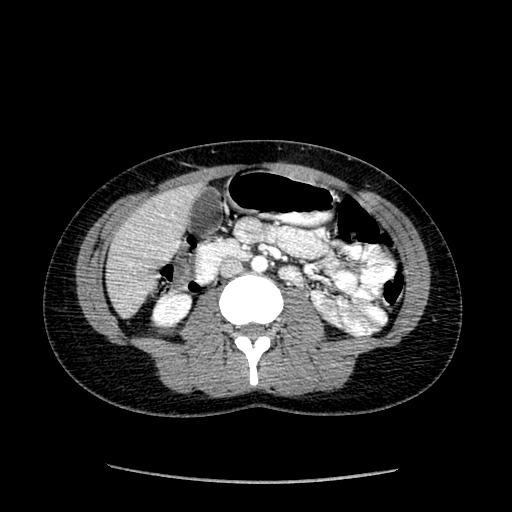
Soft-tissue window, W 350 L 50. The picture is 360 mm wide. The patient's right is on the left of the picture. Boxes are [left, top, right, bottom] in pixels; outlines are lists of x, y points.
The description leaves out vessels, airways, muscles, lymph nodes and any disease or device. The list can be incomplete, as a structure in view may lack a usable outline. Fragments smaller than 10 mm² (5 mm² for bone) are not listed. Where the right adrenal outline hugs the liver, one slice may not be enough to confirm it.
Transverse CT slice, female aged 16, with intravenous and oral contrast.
On this slice:
[{"structure": "liver", "location": ["outline 198,182 203,184 191,201 177,246 155,271 137,310 129,317 121,317 111,302 106,286 108,255 117,232 132,213 152,197 177,186"]},
{"structure": "gallbladder", "location": ["outline 205,186 212,186 219,193 222,204 222,220 219,227 213,233 206,236 199,236 190,230 189,217 196,195"]},
{"structure": "stomach", "location": ["outline 246,170 276,172 325,184 337,197 334,216 321,225 302,227 236,210 226,197 225,187 232,175"]},
{"structure": "duodenum", "location": ["outline 222,238 235,240 242,248 251,252 252,256 247,261 240,260 233,256 223,257 219,263 219,269 216,278 211,282 206,283 199,279 195,273 195,260 198,249 205,242"]},
{"structure": "small bowel", "location": ["outline 244,216 271,225 323,228 335,242 347,246 384,248 395,264 393,271 382,280 379,295 374,300 387,314 385,324 371,336 358,337 326,321 314,307 311,291 320,290 334,298 344,298 345,294 331,281 319,262 295,257 268,241 247,244 237,239 232,230", "outline 287,265 292,265 300,271 304,280 303,287 297,286 283,279 279,275 278,270 281,267"]},
{"structure": "large bowel", "location": ["outline 186,234 190,234 198,240 192,261 192,271 194,276 202,284 200,292 192,294 187,291 177,290 152,303 149,302 147,296 156,275 173,256", "outline 342,192 358,201 385,227 395,243 394,249 379,244 344,243 333,237 333,227 339,206 340,194", "outline 399,266 403,269 405,275 404,290 401,299 396,307 391,312 388,312 382,305 380,299 380,290 383,283 393,275"]},
{"structure": "right kidney", "location": ["outline 177,293 187,294 191,299 191,305 186,314 181,320 171,326 159,327 155,325 152,317 154,309 157,304 164,298"]},
{"structure": "bone", "location": ["outline 243,276 265,279 274,284 279,290 283,306 274,319 267,323 248,322 237,325 224,317 219,306 220,296 230,282", "outline 238,336 246,337 252,345 261,336 266,336 269,338 269,346 260,356 256,364 257,382 254,385 250,382 250,369 247,363 246,356 235,343 235,340"]},
{"structure": "body surface (skin)", "location": ["outline 233,140 290,140 349,154 389,175 424,208 447,244 461,291 461,328 455,351 444,371 427,389 392,407 352,415 305,415 252,407 202,417 162,417 108,403 84,389 65,371 46,334 42,300 50,260 73,216 103,184 139,162 181,148"]}]